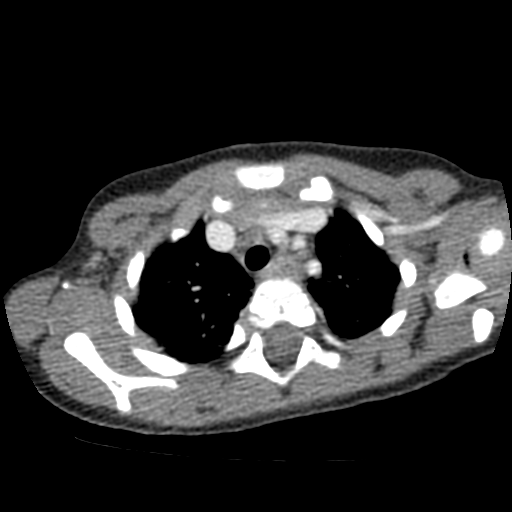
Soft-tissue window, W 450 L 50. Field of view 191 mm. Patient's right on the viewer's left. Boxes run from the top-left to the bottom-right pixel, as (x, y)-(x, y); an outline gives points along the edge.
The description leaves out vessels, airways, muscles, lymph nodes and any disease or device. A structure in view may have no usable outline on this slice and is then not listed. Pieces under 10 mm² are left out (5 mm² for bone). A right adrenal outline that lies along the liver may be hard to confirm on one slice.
Axial CT, boy, 2 years old, with intravenous and oral contrast.
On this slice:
Right lung at outline (198, 225) (202, 228) (207, 247) (230, 256) (250, 279) (251, 286) (247, 290) (249, 294) (245, 304) (231, 324) (229, 337) (216, 345) (219, 352) (210, 358) (193, 361) (182, 359) (181, 350) (169, 345) (160, 331) (144, 329) (134, 312) (141, 302) (142, 276) (148, 262) (164, 246) (176, 246). The spinal canal is at (262, 323)-(300, 364). Esophagus: (263, 256)-(302, 279). The left lung is at outline (337, 211) (346, 213) (361, 227) (399, 275) (387, 316) (375, 327) (354, 337) (341, 335) (331, 327) (324, 308) (309, 289) (313, 281) (323, 276) (316, 239). The bones are at outline (76, 332) (84, 333) (89, 338) (103, 362) (116, 373) (132, 377) (171, 378) (174, 380) (176, 387) (146, 386) (131, 389) (128, 392) (130, 408) (127, 411) (119, 409) (116, 405) (115, 396) (108, 386) (65, 349) (64, 342) (66, 338); (114, 296)-(134, 335); (126, 252)-(144, 288); outline (134, 348) (145, 349) (167, 356) (183, 364) (186, 370) (182, 373) (168, 376) (164, 376) (152, 371) (142, 363) (133, 353); (172, 229)-(185, 239); (212, 196)-(231, 212); (228, 324)-(245, 349); outline (255, 332) (258, 333) (262, 340) (262, 355) (264, 359) (282, 378) (295, 368) (305, 337) (311, 338) (322, 351) (337, 354) (339, 356) (337, 367) (331, 368) (312, 359) (296, 371) (283, 384) (254, 372) (237, 372) (232, 367) (232, 364) (247, 348) (250, 339); (236, 166)-(283, 189); (247, 281)-(315, 327); (302, 176)-(332, 199); (323, 333)-(350, 348); (357, 211)-(383, 245); (381, 312)-(403, 336); (400, 259)-(416, 285); (436, 272)-(485, 307); (474, 308)-(492, 339); (479, 228)-(503, 255). The skin surface is at outline (274, 140) (317, 140) (410, 148) (440, 156) (495, 184) (510, 203) (510, 208) (506, 207) (511, 229) (511, 282) (506, 305) (510, 304) (510, 309) (489, 350) (443, 379) (404, 395) (225, 434) (173, 436) (117, 430) (84, 421) (48, 400) (22, 359) (4, 311) (3, 301) (9, 289) (25, 276) (52, 262) (66, 249) (91, 200) (117, 178) (225, 145).